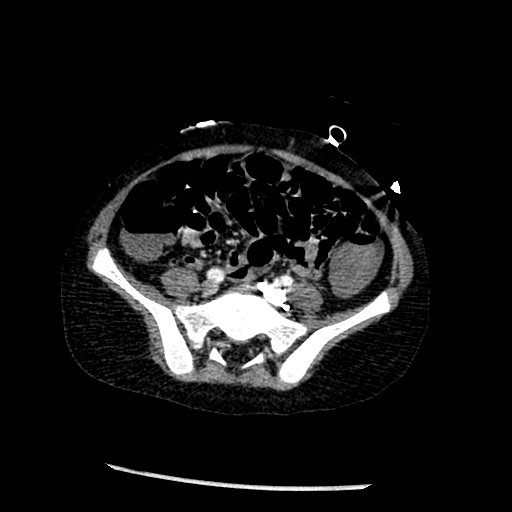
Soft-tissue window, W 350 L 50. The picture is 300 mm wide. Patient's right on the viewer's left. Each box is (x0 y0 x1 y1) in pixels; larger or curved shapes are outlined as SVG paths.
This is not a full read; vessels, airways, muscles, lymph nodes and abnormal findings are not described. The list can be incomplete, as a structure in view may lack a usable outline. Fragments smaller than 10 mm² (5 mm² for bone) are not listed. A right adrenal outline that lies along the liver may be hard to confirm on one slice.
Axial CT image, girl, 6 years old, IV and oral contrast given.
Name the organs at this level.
Large bowel and small bowel.
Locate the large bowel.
Outline M172 161L179 163L185 176L184 189L168 201L181 217V231L175 242L166 245L156 259H134L119 244L120 204L136 184L153 178Z; (168 257 179 266); outline M357 232H365L382 239L384 254L373 279L366 286L341 299L336 297L330 288L328 280L330 258L334 247L340 241Z.
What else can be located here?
Small bowel: outline M252 151L267 152L351 190L376 217L381 232L358 230L340 239L330 250L316 278L293 273L287 268L285 259L278 255L270 270L263 275L242 281L229 279L224 259L230 251L240 250L247 244L246 234L227 217V233L214 244L206 247L182 245L179 242L186 228V219L173 199L189 183L182 160L204 161L218 157L235 160Z; outline M186 254L203 260L205 262L204 268L201 271H196L185 266L181 259Z
Bone: outline M104 249L109 254L118 271L136 291L144 297L166 307L171 312L176 327L191 356L192 367L188 372L176 373L169 366L165 357L160 330L152 313L121 286L93 268L98 252Z; outline M231 293L260 298L287 320L303 326L305 331L280 352L272 348V338L265 333H256L241 340L231 337L219 327L206 332L199 346L196 347L198 342L189 337L188 330L178 317L176 309L179 306L191 307L214 302Z; (210 348 224 364); (244 354 263 367); outline M384 292L389 304V309L387 311L362 320L329 339L316 354L303 375L296 381L289 382L282 379L280 375L282 365L314 332L355 315Z
Body surface (skin): outline M208 120L295 128L326 136L383 188L419 235L429 272L427 328L409 366L381 392L364 401L326 411L291 415H223L114 387L89 375L74 360L62 325L60 272L78 223L107 187L143 154L185 128Z